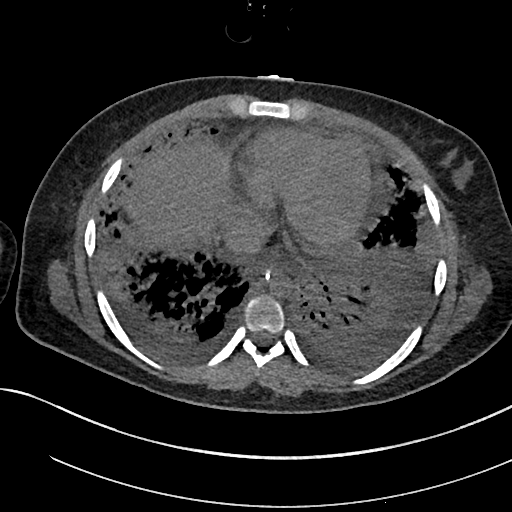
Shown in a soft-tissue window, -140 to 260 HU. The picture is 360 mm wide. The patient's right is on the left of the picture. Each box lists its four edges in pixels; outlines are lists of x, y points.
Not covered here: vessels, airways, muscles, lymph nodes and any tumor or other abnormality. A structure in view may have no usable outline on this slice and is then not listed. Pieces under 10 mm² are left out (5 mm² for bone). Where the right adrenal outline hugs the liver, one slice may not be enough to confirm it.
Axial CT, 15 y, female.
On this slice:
[{"structure": "vertebral canal", "location": ["outline (258, 331) (267, 331) (273, 334) (275, 337) (274, 342) (270, 345) (258, 346) (251, 337) (253, 333)"]},
{"structure": "right lung", "location": ["outline (242, 285) (245, 285) (246, 289) (241, 296) (240, 300) (223, 313) (221, 328) (214, 335) (202, 338) (197, 331) (197, 328) (201, 324) (204, 324) (207, 320) (206, 318) (213, 312) (215, 311) (217, 313) (220, 311) (222, 306) (216, 300) (218, 296) (227, 288) (239, 289)"]},
{"structure": "left lung", "location": ["outline (407, 193) (409, 193) (414, 199) (418, 200) (417, 207) (410, 212) (414, 224) (411, 231) (414, 238) (411, 242) (408, 243) (403, 242) (393, 233) (385, 238) (380, 234) (380, 237) (375, 242) (370, 243) (369, 236) (385, 218) (393, 218) (390, 213) (392, 209) (399, 203) (400, 199) (404, 200) (406, 198)"]},
{"structure": "heart", "location": ["outline (257, 121) (341, 127) (361, 135) (371, 145) (374, 177) (369, 211) (357, 235) (336, 256) (327, 259) (308, 257) (280, 222) (251, 205) (239, 192) (228, 161) (228, 146) (240, 129)"]},
{"structure": "esophagus", "location": ["outline (264, 267) (272, 267) (278, 275) (278, 280) (270, 283) (261, 282) (258, 278) (258, 271)"]},
{"structure": "left breast", "location": ["outline (452, 147) (467, 153) (472, 157) (475, 162) (473, 176) (469, 185) (464, 190) (460, 190) (456, 187) (449, 174) (440, 163) (440, 157) (442, 154)"]},
{"structure": "liver", "location": ["outline (200, 142) (217, 145) (229, 169) (231, 186) (221, 218) (210, 233) (190, 243) (176, 246) (145, 243) (135, 234) (130, 223) (129, 198) (134, 178) (153, 158)"]},
{"structure": "bone", "location": ["outline (90, 220) (93, 220) (95, 227) (95, 244) (93, 251) (89, 255) (84, 244) (84, 237) (88, 222)", "outline (99, 292) (102, 293) (106, 299) (117, 322) (127, 336) (132, 346) (159, 367) (156, 367) (139, 357) (118, 339) (106, 322) (100, 310) (98, 303)", "outline (118, 160) (121, 160) (119, 171) (110, 186) (105, 191) (103, 191) (102, 185) (105, 175) (113, 164)", "outline (241, 327) (245, 331) (244, 335) (233, 348) (230, 354) (217, 363) (209, 365) (210, 361) (227, 345) (237, 330)", "left=231, top=99, right=245, bottom=114", "outline (247, 339) (255, 346) (255, 352) (261, 356) (268, 355) (270, 353) (270, 349) (278, 342) (282, 345) (283, 351) (280, 354) (271, 358) (260, 367) (258, 367) (253, 357) (246, 351) (243, 346) (244, 342)", "outline (259, 296) (271, 296) (278, 302) (283, 314) (283, 326) (278, 331) (273, 333) (265, 328) (253, 331) (246, 327) (244, 309) (253, 298)", "outline (256, 101) (283, 103) (287, 104) (291, 108) (294, 105) (298, 104) (301, 106) (305, 106) (306, 113) (303, 117) (297, 119) (291, 116) (285, 118) (267, 115) (258, 116) (250, 112) (250, 105)", "outline (288, 330) (293, 334) (297, 347) (305, 359) (307, 363) (306, 364) (303, 364) (296, 359) (286, 342) (285, 333)", "outline (419, 327) (421, 330) (418, 340) (411, 351) (399, 363) (376, 379) (365, 383) (355, 382) (356, 380) (366, 376) (377, 369) (390, 358) (402, 346) (411, 334)", "outline (425, 185) (430, 190) (437, 201) (439, 209) (439, 220) (437, 223) (435, 222) (426, 201) (426, 196) (424, 192)", "outline (440, 261) (443, 261) (445, 264) (446, 278) (443, 287) (437, 294) (434, 279)"]},
{"structure": "body surface (skin)", "location": ["outline (202, 76) (263, 76) (355, 88) (408, 104) (466, 134) (489, 161) (501, 200) (510, 215) (510, 330) (480, 357) (416, 393) (377, 405) (297, 415) (226, 411) (169, 399) (89, 367) (29, 337) (18, 323) (12, 299) (0, 297) (1, 223) (15, 232) (22, 228) (32, 199) (50, 165) (64, 145) (99, 112) (147, 88)"]}]